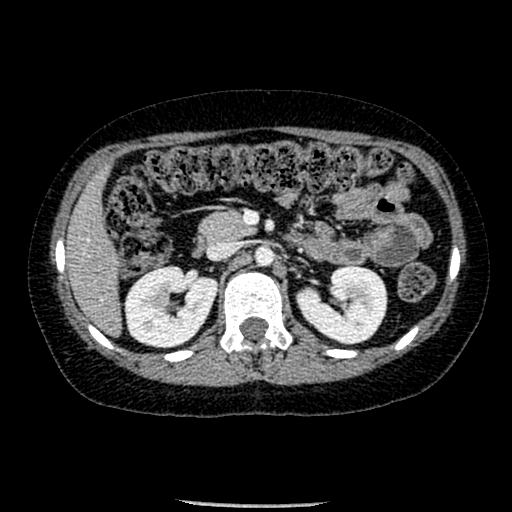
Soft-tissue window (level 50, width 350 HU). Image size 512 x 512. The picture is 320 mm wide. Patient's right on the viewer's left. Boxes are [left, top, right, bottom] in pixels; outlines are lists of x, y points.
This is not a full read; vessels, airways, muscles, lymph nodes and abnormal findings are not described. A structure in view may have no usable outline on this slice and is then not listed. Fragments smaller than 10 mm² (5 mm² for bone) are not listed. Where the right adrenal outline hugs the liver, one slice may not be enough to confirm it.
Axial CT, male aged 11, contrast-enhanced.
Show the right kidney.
Outline 167,266 176,266 188,278 206,277 215,280 216,292 204,321 187,340 167,347 147,345 136,340 128,331 124,314 126,296 132,285 143,275.
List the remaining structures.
- Liver: outline 109,164 101,205 117,268 121,331 116,337 95,325 79,307 70,285 66,261 68,227 76,202 88,182
- Large intestine: outline 280,140 336,143 364,149 384,148 391,152 393,160 379,174 363,178 352,187 314,194 268,191 242,185 182,196 153,185 151,194 159,221 173,243 171,255 165,263 147,272 133,277 123,275 108,219 108,206 120,178 145,155 157,149 178,146 264,144; outline 415,261 423,262 432,269 435,275 435,282 427,295 422,299 417,301 404,301 397,293 396,278 399,271 406,264; outline 403,160 407,160 413,169 414,178 412,181 403,180 398,175 397,165
- Duodenum: [192, 235, 204, 257]
- Pancreas: outline 220,210 234,210 240,212 243,223 246,225 255,226 258,229 257,233 251,236 244,236 239,240 210,242 200,231 199,225 212,212
- Spinal canal: outline 251,319 258,319 265,323 265,331 260,337 252,338 246,336 243,333 241,328 242,324
- Small intestine: [274, 195, 296, 205]; outline 391,181 401,182 409,188 411,201 407,209 418,213 433,232 431,245 412,260 394,267 381,266 369,259 366,263 319,261 286,241 284,232 293,224 310,220 330,222 335,218 336,209 320,199 324,194
- Left adrenal gland: [296, 256, 310, 266]
- Left kidney: outline 343,266 358,266 371,270 380,278 386,293 386,307 379,325 367,339 358,343 342,343 317,331 308,323 296,300 296,294 303,289 311,289 322,299 327,298 332,293 330,277 337,268
- Bones: [56, 242, 64, 270]; [89, 326, 112, 348]; [165, 350, 191, 361]; outline 248,273 258,273 270,278 278,290 281,298 282,324 291,337 291,341 285,348 271,344 265,335 269,326 267,321 256,315 246,317 239,325 243,337 240,349 227,351 222,347 221,340 226,331 224,306 226,289 235,277; [328, 349, 355, 358]; [396, 328, 417, 349]; [450, 249, 459, 277]
- Skin surface: outline 246,88 312,90 377,104 425,129 461,169 479,207 487,235 487,298 481,318 456,361 423,392 382,407 341,415 176,417 124,411 95,403 76,391 58,368 32,309 27,264 40,204 59,169 93,132 128,112 182,96